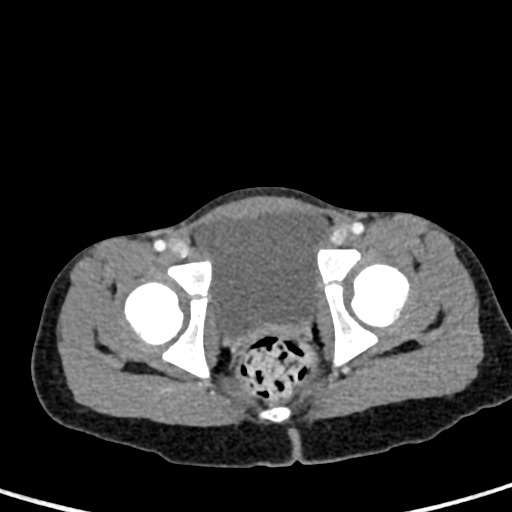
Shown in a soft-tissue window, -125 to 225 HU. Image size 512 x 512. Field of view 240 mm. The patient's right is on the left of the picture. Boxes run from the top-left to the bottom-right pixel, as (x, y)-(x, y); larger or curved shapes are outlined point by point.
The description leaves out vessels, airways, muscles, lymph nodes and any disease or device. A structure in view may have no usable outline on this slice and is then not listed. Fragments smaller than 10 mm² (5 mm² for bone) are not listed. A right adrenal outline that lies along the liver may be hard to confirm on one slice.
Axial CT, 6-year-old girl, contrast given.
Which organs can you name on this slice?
Right femoral head, urinary bladder, rectum and left femoral head.
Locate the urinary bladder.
Outline (293, 210) (319, 213) (329, 222) (315, 251) (312, 321) (309, 324) (268, 323) (245, 339) (224, 339) (213, 307) (212, 263) (204, 258) (198, 246) (196, 228) (225, 218).
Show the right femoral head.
Outline (149, 282) (163, 284) (172, 290) (177, 297) (177, 307) (183, 316) (178, 331) (160, 344) (151, 344) (141, 339) (131, 327) (124, 312) (126, 299) (131, 292) (138, 286).
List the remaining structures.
Rectum: outline (271, 332) (302, 339) (310, 346) (315, 358) (315, 369) (304, 386) (292, 398) (278, 404) (267, 404) (256, 398) (242, 383) (236, 367) (238, 350) (250, 339)
Left femoral head: outline (375, 264) (384, 264) (397, 269) (408, 283) (407, 296) (399, 316) (385, 326) (366, 323) (356, 314) (351, 304) (355, 294) (354, 279) (362, 270)
Other bones: outline (204, 261) (209, 262) (211, 275) (207, 293) (204, 296) (207, 301) (202, 335) (208, 375) (201, 377) (165, 360) (162, 355) (188, 328) (191, 318) (191, 301) (203, 297) (201, 294) (195, 293) (192, 295) (188, 293) (168, 274) (168, 270) (173, 266); (262, 408)-(289, 420); outline (322, 249) (355, 250) (359, 253) (360, 258) (348, 270) (342, 279) (331, 280) (325, 283) (318, 265) (318, 253); outline (333, 283) (342, 288) (342, 301) (349, 316) (362, 328) (371, 332) (377, 338) (375, 343) (339, 365) (334, 362) (334, 323) (330, 305) (325, 293) (326, 286)
Outer skin contour: outline (261, 186) (299, 190) (352, 209) (414, 214) (459, 237) (478, 258) (500, 305) (510, 317) (510, 402) (478, 412) (436, 437) (414, 445) (330, 464) (246, 471) (219, 471) (171, 463) (143, 451) (75, 431) (53, 419) (36, 395) (30, 362) (46, 295) (60, 270) (79, 252) (101, 240) (173, 224) (223, 194)